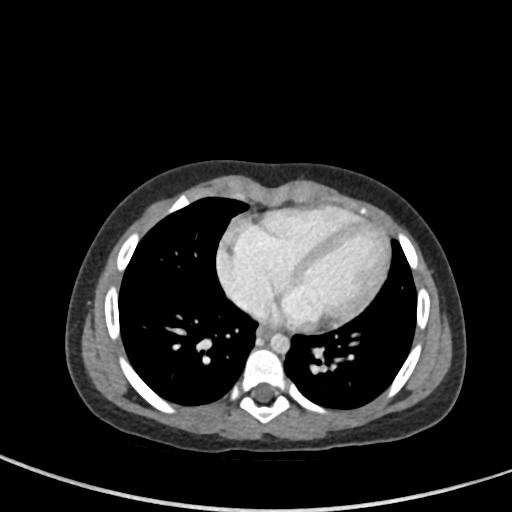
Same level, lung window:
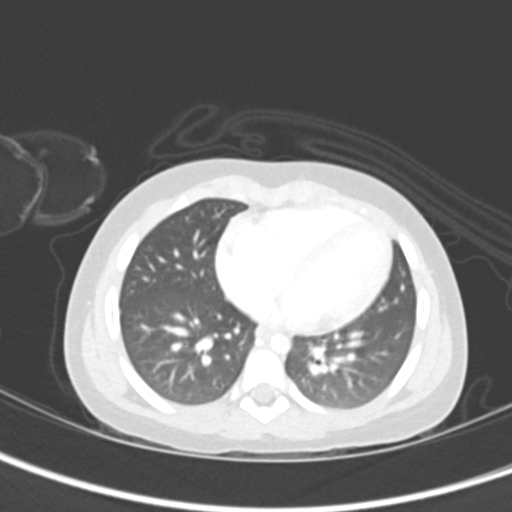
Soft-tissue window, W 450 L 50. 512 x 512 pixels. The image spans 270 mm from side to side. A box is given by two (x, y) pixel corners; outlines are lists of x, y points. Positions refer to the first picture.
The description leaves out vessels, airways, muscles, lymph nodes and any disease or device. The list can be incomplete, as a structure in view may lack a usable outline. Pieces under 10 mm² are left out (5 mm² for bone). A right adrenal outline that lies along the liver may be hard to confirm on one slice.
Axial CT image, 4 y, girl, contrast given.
On this slice:
- Vertebral canal: (255, 384)-(271, 402)
- Right lung: outline (203, 198) (226, 198) (246, 206) (227, 222) (215, 248) (213, 265) (225, 298) (256, 325) (253, 344) (233, 384) (212, 401) (190, 405) (163, 397) (134, 368) (122, 338) (118, 303) (126, 269) (142, 239) (159, 222) with a hole (164, 325) (184, 327) (188, 334) (177, 336) (167, 332) with a hole (206, 335) (212, 336) (214, 344) (208, 351) (212, 362) (203, 366) (193, 346) with a hole (176, 341) (180, 341) (182, 346) (173, 352) (171, 345)
- Left lung: outline (393, 242) (400, 246) (407, 261) (416, 295) (415, 327) (407, 355) (388, 386) (370, 401) (351, 408) (315, 403) (300, 391) (284, 370) (292, 338) (296, 335) (318, 336) (337, 330) (362, 313) (388, 277) with a hole (317, 345) (325, 348) (324, 353) (329, 360) (349, 353) (355, 357) (341, 362) (332, 372) (313, 375) (309, 364) (316, 360) (310, 349)
- Heart: outline (316, 203) (337, 206) (363, 216) (385, 232) (389, 241) (385, 279) (353, 318) (327, 331) (297, 332) (260, 321) (230, 299) (223, 289) (216, 267) (220, 240) (238, 215)
- Esophagus: (256, 324)-(276, 339)
- Bone: (105, 288)-(118, 338); outline (134, 234) (137, 236) (137, 242) (133, 252) (126, 265) (122, 269) (119, 269) (117, 265) (117, 257) (119, 251) (124, 243); outline (121, 358) (127, 363) (138, 377) (173, 411) (165, 412) (158, 409) (135, 389) (126, 377) (122, 369) (120, 363); (170, 196)-(188, 211); outline (280, 396) (286, 399) (288, 407) (266, 422) (260, 421) (240, 406) (242, 400) (247, 397) (258, 408) (271, 408); (243, 350)-(283, 390); outline (292, 384) (304, 398) (321, 408) (323, 411) (320, 412) (309, 409) (298, 402) (290, 393) (290, 386); outline (418, 345) (420, 347) (420, 352) (414, 368) (403, 385) (394, 394) (390, 395) (389, 393) (396, 376) (411, 352); (399, 235)-(417, 267); (417, 289)-(429, 327)
- Body surface (skin): outline (217, 159) (318, 163) (345, 168) (386, 185) (418, 212) (447, 258) (465, 327) (464, 376) (457, 398) (443, 418) (424, 431) (386, 443) (299, 453) (200, 453) (123, 433) (88, 408) (68, 370) (65, 329) (74, 283) (92, 241) (118, 204) (144, 182) (178, 166)